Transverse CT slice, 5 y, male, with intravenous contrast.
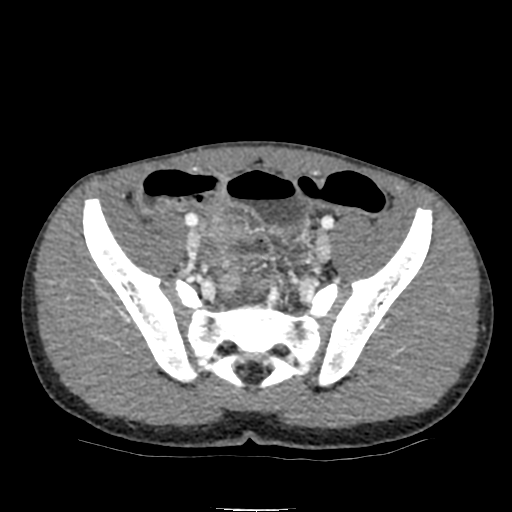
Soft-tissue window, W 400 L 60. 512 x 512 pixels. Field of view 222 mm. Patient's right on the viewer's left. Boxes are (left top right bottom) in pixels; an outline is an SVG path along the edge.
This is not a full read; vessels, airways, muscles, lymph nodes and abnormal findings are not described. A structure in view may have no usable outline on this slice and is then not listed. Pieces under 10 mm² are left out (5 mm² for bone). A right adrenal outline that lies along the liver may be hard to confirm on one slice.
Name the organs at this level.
Small intestine and large intestine.
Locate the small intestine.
Outline M252 168L288 178L305 203L309 221L304 234L303 265L298 270L281 266L267 268L263 274L260 299L223 309L214 304L216 279L209 266L198 257L201 249L199 221L201 216L210 214L221 204L227 180Z.
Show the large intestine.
Outline M163 166L219 175L224 179L219 203L208 212L192 210L180 213L144 207L135 196L136 185L147 173Z; (264 269 281 288); outline M341 168L357 169L374 180L387 194L388 204L386 209L378 215H371L353 209L318 207L309 203L296 185V178L302 173L320 179Z.
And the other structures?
Bones: outline M94 198L99 201L107 226L127 258L143 272L159 278L158 287L173 308L188 363L196 374L192 379H178L159 365L123 302L92 258L83 233V211L85 201Z; outline M178 282L191 286L197 292L201 302L199 310L226 312L269 306L289 316L313 318L319 326L320 342L307 363L308 369L262 386L275 369L270 358L288 356L291 350L284 343H276L264 352H248L230 339L220 342L213 353L219 358L237 357L231 365L241 385L200 365V357L187 335L195 310L182 303L177 294Z; (310 283 337 316); outline M418 208L430 210L432 220L430 242L421 266L382 316L352 367L337 380L321 384L319 375L332 327L352 294V283L371 277L386 265L403 243Z
Skin surface: outline M230 141H281L329 150L360 164L417 180L439 193L454 208L469 230L487 272L493 302V325L489 348L477 377L462 400L444 418L406 439L354 450L297 451L256 445L175 449L136 443L104 433L67 412L50 397L36 374L26 346L21 292L30 252L55 205L76 182L93 172Z